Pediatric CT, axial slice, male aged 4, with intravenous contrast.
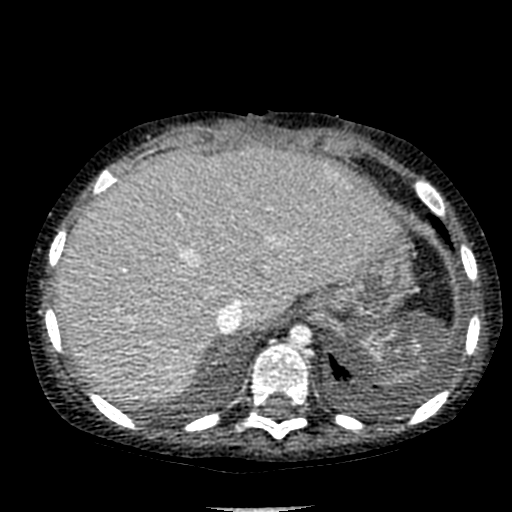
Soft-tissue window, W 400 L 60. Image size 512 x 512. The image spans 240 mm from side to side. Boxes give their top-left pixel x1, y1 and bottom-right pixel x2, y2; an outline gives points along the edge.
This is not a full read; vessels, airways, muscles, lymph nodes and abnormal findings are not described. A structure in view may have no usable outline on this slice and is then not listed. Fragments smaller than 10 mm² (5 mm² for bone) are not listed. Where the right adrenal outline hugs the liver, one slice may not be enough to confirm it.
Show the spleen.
Outline [405, 311, 425, 312, 445, 324, 449, 336, 435, 354, 416, 363, 391, 366, 372, 361, 358, 350, 350, 333, 352, 321, 383, 321].
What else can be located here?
- Liver: outline [241, 148, 290, 152, 337, 169, 391, 214, 399, 225, 399, 237, 366, 258, 344, 278, 310, 287, 298, 294, 280, 313, 215, 339, 189, 385, 176, 398, 164, 403, 140, 405, 105, 395, 89, 382, 77, 365, 66, 342, 58, 312, 57, 287, 62, 257, 76, 224, 106, 192, 146, 166, 173, 157, 210, 155]
- Spinal canal: x1=266 y1=395 x2=292 y2=420
- Esophagus: x1=303 y1=293 x2=327 y2=310
- Stomach: outline [392, 249, 398, 249, 411, 264, 411, 281, 405, 302, 393, 313, 381, 317, 368, 318, 357, 315, 338, 300, 339, 292, 347, 287, 370, 261]
- Left lung: x1=430 y1=216 x2=449 y2=242
- Bones: x1=45 y1=310 x2=60 y2=350; x1=50 y1=232 x2=65 y2=265; outline [94, 394, 99, 396, 124, 414, 131, 421, 133, 426, 126, 427, 107, 417, 99, 410, 92, 400, 91, 397]; x1=94 y1=171 x2=115 y2=192; x1=186 y1=414 x2=217 y2=431; outline [251, 414, 268, 418, 277, 424, 294, 418, 302, 418, 306, 423, 301, 427, 291, 429, 280, 438, 273, 436, 266, 429, 261, 427, 249, 426, 243, 431, 235, 431, 234, 426, 237, 423, 247, 419]; x1=252 y1=344 x2=307 y2=404; x1=336 y1=415 x2=361 y2=429; outline [442, 392, 447, 393, 445, 400, 435, 412, 422, 421, 412, 423, 412, 418, 417, 410, 427, 401]; outline [419, 182, 428, 184, 439, 195, 441, 202, 443, 204, 443, 212, 441, 214, 436, 213, 420, 197, 416, 190, 416, 185]; x1=461 y1=246 x2=476 y2=278; x1=466 y1=317 x2=479 y2=353
- Skin surface: outline [196, 111, 242, 114, 314, 112, 344, 118, 409, 142, 429, 157, 453, 183, 477, 219, 493, 256, 501, 292, 501, 322, 481, 375, 451, 418, 421, 435, 364, 453, 312, 461, 262, 463, 182, 458, 137, 449, 87, 433, 66, 421, 55, 410, 36, 375, 26, 329, 27, 272, 41, 227, 70, 181, 109, 141, 145, 122]